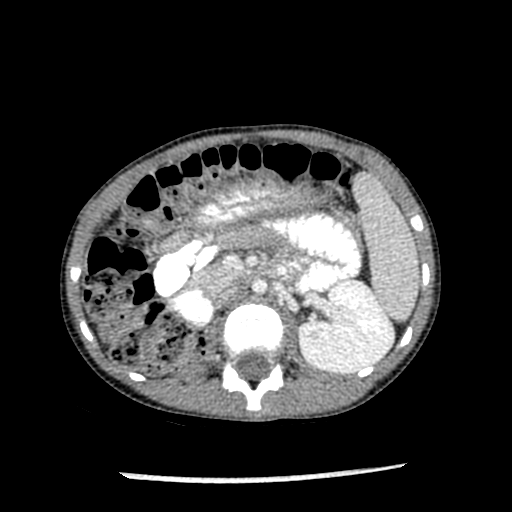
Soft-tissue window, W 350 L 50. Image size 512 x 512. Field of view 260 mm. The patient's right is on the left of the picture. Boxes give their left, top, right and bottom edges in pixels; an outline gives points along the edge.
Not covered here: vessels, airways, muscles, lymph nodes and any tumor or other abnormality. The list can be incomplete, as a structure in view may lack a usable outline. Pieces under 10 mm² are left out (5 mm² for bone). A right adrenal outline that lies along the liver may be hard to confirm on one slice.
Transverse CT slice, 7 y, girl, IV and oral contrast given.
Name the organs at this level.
Large intestine, small intestine, duodenum, pancreas, stomach, spinal canal, left kidney and spleen.
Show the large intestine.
Outline (274, 141) (309, 144) (346, 159) (355, 171) (349, 193) (343, 197) (320, 185) (277, 184) (258, 175) (234, 179) (209, 193) (187, 213) (176, 229) (153, 242) (150, 263) (154, 288) (161, 301) (191, 327) (202, 329) (212, 325) (216, 329) (217, 338) (211, 355) (193, 371) (167, 379) (147, 378) (112, 363) (82, 304) (82, 264) (92, 238) (120, 219) (120, 210) (129, 190) (153, 169) (219, 144) (254, 142) (261, 146); 59.5 cm².
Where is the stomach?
Outline (247, 178) (261, 178) (278, 186) (307, 186) (319, 192) (325, 201) (307, 209) (241, 219) (206, 230) (197, 230) (192, 226) (192, 214) (202, 201) (219, 189); 10.6 cm².
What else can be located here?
- Small intestine: outline (320, 209) (338, 210) (354, 224) (363, 247) (359, 273) (355, 277) (339, 279) (321, 293) (313, 290) (299, 293) (294, 268) (280, 255) (259, 247) (231, 249) (217, 261) (202, 267) (176, 293) (162, 298) (157, 292) (152, 252) (154, 242) (159, 238) (179, 230) (205, 232) (250, 219); 27.5 cm²
- Duodenum: outline (189, 289) (200, 289) (204, 291) (213, 304) (214, 314) (210, 321) (204, 326) (197, 326) (190, 323) (183, 318) (170, 304) (170, 300) (173, 297); outline (275, 261) (284, 262) (290, 268) (294, 275) (293, 281) (287, 282) (273, 279) (270, 277) (268, 269) (269, 266); 4.2 cm²
- Pancreas: outline (214, 264) (220, 264) (225, 267) (237, 278) (215, 298) (213, 298) (204, 289) (200, 287) (188, 287) (191, 281) (198, 273); 2.5 cm²
- Spinal canal: outline (248, 354) (259, 354) (267, 359) (268, 367) (263, 374) (257, 377) (251, 377) (244, 374) (239, 369) (239, 360) (243, 356)
- Left kidney: outline (349, 279) (362, 282) (372, 291) (395, 329) (394, 342) (378, 361) (365, 369) (348, 375) (325, 373) (315, 369) (302, 354) (298, 345) (298, 327) (311, 321) (334, 320) (338, 310) (328, 297) (328, 290); 15.9 cm²
- Spleen: outline (363, 171) (371, 173) (390, 195) (417, 248) (418, 292) (411, 314) (404, 321) (396, 321) (388, 315) (373, 288) (362, 217) (352, 190) (355, 176); 15.5 cm²
- Bones: left=70, top=267, right=80, bottom=280; left=80, top=321, right=92, bottom=340; left=130, top=373, right=144, bottom=380; outline (228, 364) (237, 373) (238, 377) (242, 379) (251, 390) (255, 390) (261, 381) (267, 378) (277, 365) (280, 367) (283, 383) (276, 390) (269, 389) (262, 395) (259, 402) (259, 409) (248, 409) (248, 401) (244, 393) (238, 390) (230, 391) (223, 386) (223, 373) (225, 367); outline (246, 304) (267, 306) (270, 311) (273, 311) (279, 317) (279, 321) (283, 327) (279, 344) (274, 349) (268, 349) (263, 346) (252, 346) (236, 353) (226, 343) (224, 331) (228, 316) (236, 308); left=358, top=367, right=372, bottom=376; left=400, top=327, right=412, bottom=346; left=411, top=215, right=422, bottom=230; left=422, top=264, right=429, bottom=285
- Skin surface: outline (266, 124) (306, 125) (337, 132) (377, 148) (399, 167) (422, 200) (437, 238) (441, 285) (433, 324) (415, 356) (391, 383) (367, 402) (338, 415) (249, 424) (175, 415) (147, 407) (99, 377) (79, 353) (68, 333) (60, 300) (60, 268) (72, 225) (85, 203) (110, 177) (146, 153) (201, 130)